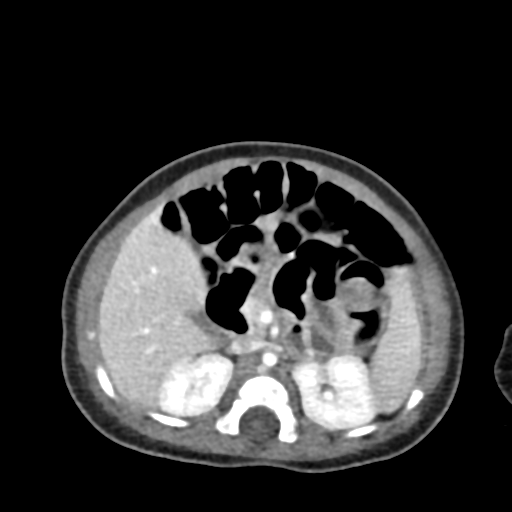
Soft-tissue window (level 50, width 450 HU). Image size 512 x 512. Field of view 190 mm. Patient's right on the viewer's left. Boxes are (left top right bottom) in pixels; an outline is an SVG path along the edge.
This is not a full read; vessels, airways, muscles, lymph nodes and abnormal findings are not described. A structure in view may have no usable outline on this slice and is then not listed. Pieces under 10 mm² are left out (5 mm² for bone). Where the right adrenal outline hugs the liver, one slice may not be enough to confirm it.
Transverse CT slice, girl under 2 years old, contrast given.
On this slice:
| Structure | Location |
|---|---|
| Liver | outline M153 210L157 213L158 226L186 244L197 258L205 290L200 307L191 309L187 318L198 332L219 344L216 349L185 353L168 365L157 386L156 411L129 401L117 390L106 369L98 334L101 297L116 256L132 229Z; 19.5 cm² |
| Right kidney | outline M203 354L225 356L234 366L229 383L220 400L209 411L193 417H179L166 413L157 402L160 384L165 373L183 357Z; 5.1 cm² |
| Large intestine | outline M266 158L298 162L374 207L406 240L415 263L389 267L377 265L345 245L334 226L326 224L314 206L305 205L290 214L284 211L270 213L253 223L230 227L212 247L220 265L216 280L208 286L193 247L159 225V209L166 201L238 164Z; 18.6 cm² |
| Gallbladder | (189 310 221 337) |
| Duodenum | outline M240 259L258 276L255 287L243 304V312L248 319L266 326L267 332L264 338L231 336L211 322L203 308L206 293L217 282L220 270Z; (280 321 314 359); 5.7 cm² |
| Small intestine | outline M277 213L287 214L309 236L328 226L333 227L345 247L386 270L387 317L375 346L366 358L355 353H343L319 359L310 328L304 321L280 319L264 297L253 295L261 269L268 260L263 246L247 245L238 258L224 265L215 253V244L232 227L251 225Z; 19.2 cm² |
| Spinal canal | (240 406 279 442) |
| Stomach | (243 246 266 268); (291 207 324 234); 1.5 cm² |
| Pancreas | (245 298 268 318) |
| Left kidney | outline M342 355L357 356L366 364L377 413L370 422L363 425L329 430L304 414L298 385L292 376V367L302 361L324 364L331 358Z; 6.8 cm² |
| Spleen | outline M398 265L406 266L409 271L423 345L419 372L407 399L397 412L385 416L376 407L370 361L388 324L391 311L390 273Z; 7.1 cm² |
| Bones | (97 367 114 396); (151 413 186 426); outline M261 375L273 378L282 385L287 393L286 403L295 420L293 433L296 437L291 442L282 441L279 438L280 420L271 408L263 404L250 406L242 413L238 420V431L235 434L224 433L216 427L217 422L230 411L233 403L240 397L239 391L242 386L249 379Z; (348 425 375 436); (407 389 422 408) |
| Skin surface | outline M234 142L307 146L344 156L388 182L417 211L439 243L453 271L463 304V367L455 394L439 422L406 451L375 463L323 473L274 467L198 465L141 453L109 439L74 402L62 371L60 317L66 278L78 252L110 211L147 176L191 152Z; (496 332 511 396) |